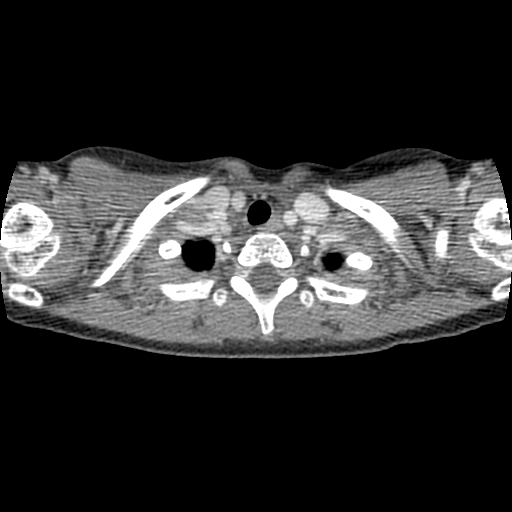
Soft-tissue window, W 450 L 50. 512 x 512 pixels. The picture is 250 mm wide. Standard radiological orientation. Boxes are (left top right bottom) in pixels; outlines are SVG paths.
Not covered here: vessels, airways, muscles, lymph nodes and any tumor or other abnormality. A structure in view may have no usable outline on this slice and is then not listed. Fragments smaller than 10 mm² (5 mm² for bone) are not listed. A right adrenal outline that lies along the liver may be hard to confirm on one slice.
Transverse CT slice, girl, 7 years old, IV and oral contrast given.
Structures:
Spinal canal at (251 264 279 292). The right lung is at (182 240 214 271). Left lung at (326 257 339 268). Esophagus at (260 211 283 233). Bones: outline M19 203H28L38 207L49 218L52 223V231L59 237V246L56 252L32 275H22L12 270L6 261L5 249L1 245L3 220L7 212Z; (8 284 41 305); outline M191 180H197L199 182L200 187L198 190L188 200L167 213L146 231L111 277L99 285L97 280L130 243L136 222L146 206L163 192Z; (159 240 180 258); (164 281 211 300); (214 288 229 304); outline M234 276H243L251 287L255 297L263 304H267L273 299L280 285L285 280L289 278L295 279L297 283L295 288L290 293L284 296L275 307L272 318L273 326L269 332L266 333L262 330L260 319L253 306L242 295L232 288L231 280Z; (238 233 291 267); (301 292 313 307); (311 278 364 303); outline M331 190L348 192L366 200L372 201L383 208L390 215L394 222L391 239L383 234L370 222L331 198L328 195V192Z; (348 252 371 269); (436 230 447 255); (470 198 511 269); (493 280 509 298). Skin surface: outline M95 146L125 148L181 161L235 157L266 167L302 162L341 166L399 148H425L452 156L485 160L494 168L510 207V302L495 321L465 333L371 353L316 358L237 359L166 355L23 325L10 316L1 302V208L14 174L27 162L50 160Z.